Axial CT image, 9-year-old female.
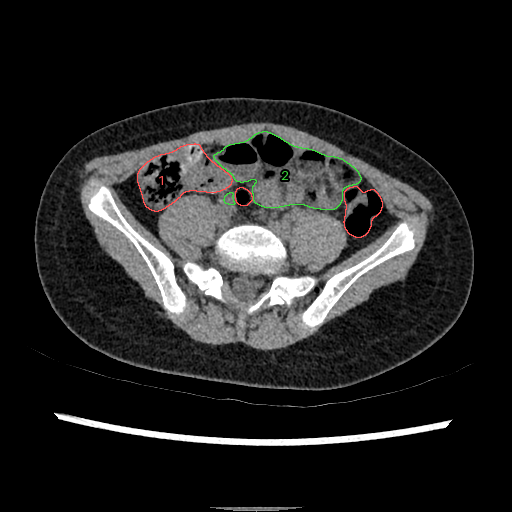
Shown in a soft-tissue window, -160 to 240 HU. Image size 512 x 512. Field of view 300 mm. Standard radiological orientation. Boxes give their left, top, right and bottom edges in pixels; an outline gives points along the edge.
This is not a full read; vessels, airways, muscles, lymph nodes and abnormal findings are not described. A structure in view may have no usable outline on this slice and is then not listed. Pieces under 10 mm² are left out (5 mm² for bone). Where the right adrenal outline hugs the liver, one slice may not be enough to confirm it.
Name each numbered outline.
1: large bowel
2: small bowel
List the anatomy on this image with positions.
- Large bowel: outline (194, 143) (199, 144) (206, 155) (231, 176) (231, 184) (216, 192) (186, 191) (174, 202) (158, 211) (146, 207) (137, 182) (139, 169) (155, 156); left=235, top=187, right=252, bottom=205; outline (353, 186) (357, 186) (363, 192) (374, 189) (382, 201) (380, 212) (372, 219) (368, 232) (361, 237) (355, 237) (349, 234) (345, 229) (343, 222) (346, 208) (344, 191); area 19.7 cm²
- Small bowel: outline (262, 131) (294, 146) (341, 158) (358, 171) (361, 179) (343, 189) (342, 200) (334, 209) (303, 204) (261, 206) (253, 200) (252, 186) (256, 181) (236, 181) (213, 155) (229, 144) (243, 142); left=223, top=192, right=235, bottom=204; area 25.1 cm²
- Bone: outline (101, 187) (109, 191) (119, 212) (132, 229) (163, 253) (172, 263) (175, 282) (185, 298) (185, 304) (181, 311) (170, 311) (164, 305) (155, 278) (134, 243) (121, 230) (89, 208) (90, 200); outline (188, 263) (197, 266) (202, 271) (206, 271) (211, 268) (219, 273) (222, 279) (222, 284) (220, 286) (220, 298) (207, 294) (204, 289) (201, 289) (195, 282) (189, 278) (184, 270) (184, 267); outline (240, 226) (258, 226) (271, 232) (280, 241) (285, 254) (282, 257) (275, 258) (271, 256) (264, 258) (252, 253) (247, 258) (236, 259) (230, 256) (225, 252) (227, 251) (226, 250) (219, 246) (218, 242) (226, 232); outline (279, 277) (289, 279) (310, 278) (313, 280) (313, 285) (303, 295) (295, 295) (292, 297) (289, 303) (284, 300) (281, 304) (275, 303) (271, 305) (270, 298) (267, 297) (257, 308) (250, 311) (249, 309) (268, 293) (273, 282); outline (403, 223) (413, 234) (414, 246) (409, 250) (384, 260) (361, 274) (338, 298) (319, 323) (313, 326) (308, 325) (303, 320) (303, 314) (323, 291) (327, 282) (336, 274) (357, 265) (375, 253)
- Body surface (skin): outline (231, 97) (294, 100) (342, 112) (397, 140) (427, 161) (444, 178) (457, 197) (469, 226) (473, 274) (461, 313) (436, 342) (410, 360) (360, 383) (331, 390) (306, 391) (234, 385) (144, 369) (92, 348) (64, 324) (42, 287) (34, 246) (38, 205) (57, 164) (82, 139) (114, 122) (165, 106)